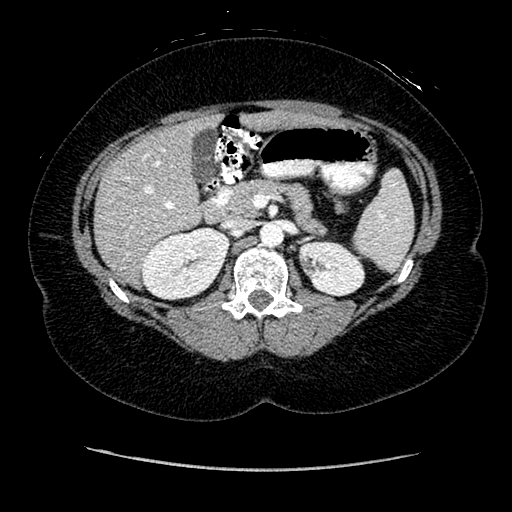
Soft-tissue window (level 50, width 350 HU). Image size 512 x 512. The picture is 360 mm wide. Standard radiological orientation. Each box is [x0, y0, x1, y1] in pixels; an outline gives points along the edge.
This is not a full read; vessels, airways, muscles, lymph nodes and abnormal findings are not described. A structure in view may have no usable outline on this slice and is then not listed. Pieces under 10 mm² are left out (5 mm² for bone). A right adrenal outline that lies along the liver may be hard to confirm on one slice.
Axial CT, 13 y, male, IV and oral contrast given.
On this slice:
- Liver: outline 213,114 223,116 216,126 198,128 192,134 188,147 188,172 199,193 201,218 189,228 164,236 148,249 140,267 141,287 136,288 106,264 96,246 94,208 102,175 119,155 140,140 175,124; [241, 111, 346, 130]; area 63.5 cm²
- Right kidney: outline 200,228 216,230 229,241 224,260 212,282 202,291 183,298 164,298 149,291 142,278 142,266 151,248 168,236; area 22.9 cm²
- Gallbladder: [190, 127, 217, 182]; area 6.2 cm²
- Large bowel: outline 228,114 236,115 244,129 257,132 261,136 262,142 259,147 250,150 253,156 253,164 240,180 235,183 222,183 211,194 204,195 200,189 215,176 215,148 222,130 222,120; outline 323,190 331,195 347,200 350,204 349,210 344,213 337,214 335,211 334,202 323,194; area 13.8 cm²
- Duodenum: [202, 186, 233, 224]; area 3.9 cm²
- Pancreas: outline 251,179 297,183 303,186 311,200 311,217 326,228 326,233 324,235 317,235 301,229 296,223 289,198 282,193 255,193 252,197 252,203 260,211 259,215 254,218 233,217 226,207 235,191 235,187 240,182; area 12.0 cm²
- Vertebral canal: [249, 290, 270, 308]
- Stomach: outline 302,126 347,127 362,132 371,141 376,154 376,168 371,180 360,190 341,195 325,185 317,169 305,177 265,177 258,157 262,145 281,130; area 30.2 cm²
- Left kidney: outline 313,242 336,243 351,252 363,269 364,275 361,285 345,295 332,295 315,287 300,263 300,248; area 13.1 cm²
- Spleen: outline 393,167 401,172 405,181 413,207 414,229 409,246 397,269 393,273 388,273 357,251 352,238 362,213 380,190 384,174; area 20.9 cm²
- Bone: [110, 280, 128, 301]; outline 251,249 274,252 283,260 287,270 285,296 292,302 299,304 301,306 300,311 288,311 279,317 263,313 258,316 253,312 246,312 242,317 237,318 228,309 222,307 224,303 233,299 232,295 236,294 234,278 236,262 243,253 with a hole 262,286 273,296 273,301 259,312 250,305 247,297 255,288; [398, 260, 411, 281]
- Body surface (skin): outline 254,35 310,40 373,64 403,82 438,120 469,163 479,189 482,222 477,245 487,271 485,307 474,338 454,362 425,383 392,397 335,413 301,413 263,404 217,421 163,417 98,391 79,377 54,349 44,326 42,299 30,264 30,211 44,171 65,136 120,77 154,56 185,44